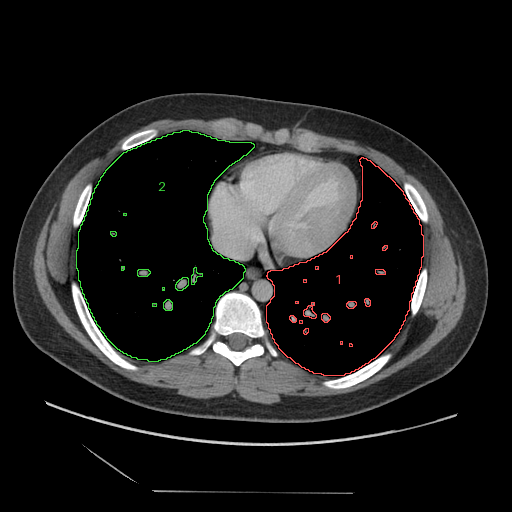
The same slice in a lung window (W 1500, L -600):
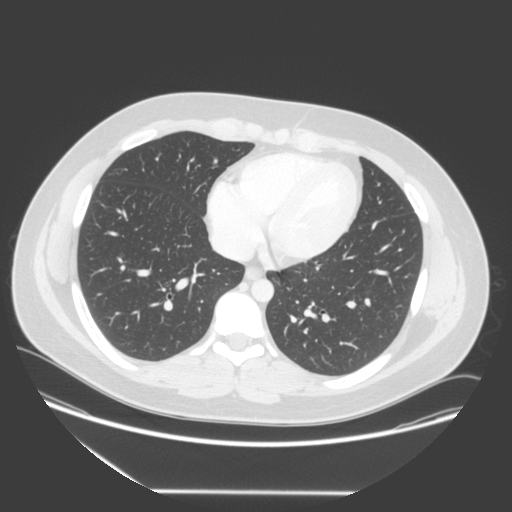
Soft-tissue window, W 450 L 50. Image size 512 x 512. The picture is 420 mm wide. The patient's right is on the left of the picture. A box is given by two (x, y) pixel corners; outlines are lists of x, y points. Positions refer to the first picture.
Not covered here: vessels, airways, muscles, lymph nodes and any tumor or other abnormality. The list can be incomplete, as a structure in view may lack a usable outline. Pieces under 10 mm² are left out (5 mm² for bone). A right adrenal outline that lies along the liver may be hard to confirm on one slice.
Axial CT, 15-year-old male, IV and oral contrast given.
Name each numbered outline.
1: left lung
2: right lung
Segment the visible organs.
- Spinal canal: (228, 332)-(248, 349)
- Right lung: outline (182, 130) (218, 140) (254, 144) (246, 155) (214, 181) (207, 195) (207, 210) (203, 217) (212, 249) (224, 258) (242, 264) (245, 271) (243, 278) (216, 301) (211, 322) (196, 343) (166, 359) (148, 361) (117, 349) (96, 324) (78, 280) (78, 231) (100, 177) (123, 152) with a hole (195, 267) (196, 272) (202, 275) (197, 276) (192, 284) with a hole (139, 269) (147, 269) (150, 272) (146, 276) (139, 276) (137, 274) with a hole (183, 277) (188, 279) (188, 284) (178, 290) (175, 285) with a hole (167, 299) (172, 303) (170, 310) (163, 307)
- Left lung: outline (361, 157) (378, 166) (403, 191) (421, 225) (423, 256) (409, 310) (394, 339) (358, 369) (344, 375) (323, 375) (295, 363) (274, 342) (266, 322) (266, 305) (274, 295) (274, 286) (266, 275) (270, 270) (281, 270) (325, 252) (348, 230) (362, 199) with a hole (376, 269) (382, 269) (385, 273) (377, 274) with a hole (349, 301) (356, 304) (349, 308) (346, 305) with a hole (309, 305) (316, 315) (314, 318) (303, 314) with a hole (323, 313) (330, 317) (326, 322) (321, 318)
- Heart: outline (277, 151) (331, 160) (348, 167) (357, 188) (353, 216) (329, 246) (301, 261) (280, 267) (262, 267) (225, 257) (211, 246) (209, 240) (207, 216) (212, 192) (235, 167)
- Esophagus: (245, 268)-(260, 279)
- Bones: outline (73, 285) (75, 285) (80, 292) (85, 307) (93, 323) (103, 338) (113, 351) (124, 361) (133, 366) (134, 369) (123, 367) (114, 362) (94, 342) (82, 323) (76, 309) (72, 290); outline (88, 185) (91, 187) (89, 199) (83, 216) (76, 225) (74, 224) (74, 213) (76, 210) (76, 206) (82, 192); outline (147, 128) (155, 130) (156, 134) (153, 137) (126, 149) (122, 147) (123, 144) (130, 137); (192, 349)-(203, 353); (204, 332)-(215, 347); outline (218, 342) (224, 344) (230, 351) (236, 352) (243, 352) (251, 348) (252, 346) (258, 344) (263, 348) (263, 352) (260, 355) (249, 357) (239, 365) (236, 365) (230, 359) (214, 351) (213, 346); (214, 293)-(263, 337); (268, 344)-(276, 355); outline (384, 356) (388, 356) (388, 358) (377, 371) (353, 385) (338, 388) (331, 387) (325, 383) (332, 380) (338, 380) (340, 378) (353, 374); outline (406, 184) (412, 186) (419, 194) (425, 206) (427, 214) (426, 220) (423, 220) (416, 212) (407, 195) (405, 189); outline (423, 271) (425, 271) (426, 273) (425, 289) (421, 303) (416, 312) (414, 313) (412, 310) (412, 299) (418, 280)
- Skin surface: outline (190, 92) (232, 94) (343, 110) (391, 128) (436, 162) (465, 203) (479, 233) (487, 264) (487, 300) (481, 324) (465, 355) (448, 373) (392, 403) (337, 421) (305, 425) (213, 421) (158, 413) (117, 399) (60, 365) (30, 340) (16, 312) (12, 275) (20, 230) (38, 190) (69, 150) (111, 116) (151, 98)